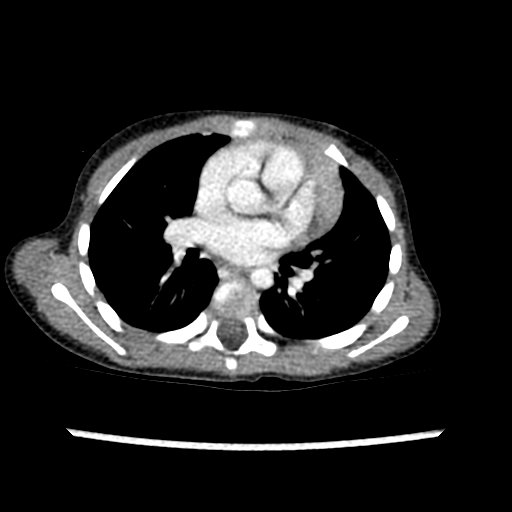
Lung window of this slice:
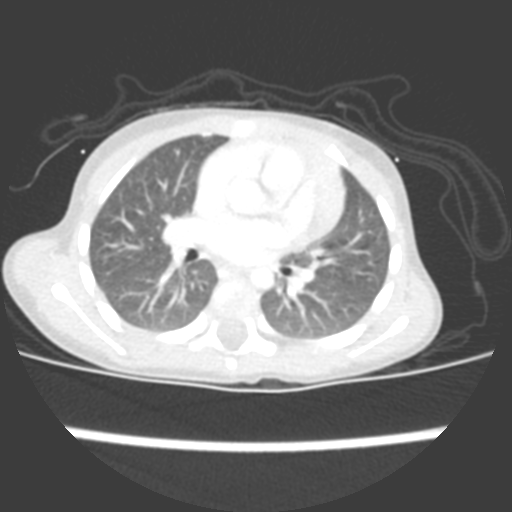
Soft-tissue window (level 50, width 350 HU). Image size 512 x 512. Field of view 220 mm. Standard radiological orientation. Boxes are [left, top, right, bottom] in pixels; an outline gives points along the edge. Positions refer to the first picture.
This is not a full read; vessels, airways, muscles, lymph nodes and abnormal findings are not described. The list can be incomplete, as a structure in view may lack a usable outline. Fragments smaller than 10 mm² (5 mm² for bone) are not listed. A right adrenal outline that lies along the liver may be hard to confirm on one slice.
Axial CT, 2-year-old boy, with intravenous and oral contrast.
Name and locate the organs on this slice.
Right lung: outline 193,134 218,134 227,140 204,161 191,211 180,217 168,217 162,238 169,247 175,267 193,248 200,258 213,265 217,282 206,306 186,325 168,330 137,327 116,312 96,282 89,260 91,225 112,191 141,159 170,140; about 30.7 cm² on this slice
Heart: outline 258,141 280,144 299,154 313,181 314,204 304,232 277,258 260,267 245,267 223,259 205,245 196,218 196,205 206,161 228,146; about 22.1 cm² on this slice
Spinal canal: [218, 319, 246, 346]
Esophagus: [232, 268, 251, 283]
Left lung: outline 344,172 353,176 370,195 385,225 389,241 385,279 367,310 348,327 324,335 284,333 266,318 261,305 262,296 273,289 287,308 292,300 300,314 305,314 298,295 306,291 306,285 314,279 318,268 334,260 320,244 344,211; [287, 254, 310, 266]; about 18.1 cm² on this slice
Thymus: outline 265,137 282,137 306,142 322,151 332,163 340,183 341,208 334,223 318,236 310,236 317,199 317,182 312,170 297,149; about 4.4 cm² on this slice
Skeleton: outline 56,283 60,283 66,288 72,299 86,317 97,328 122,348 124,353 119,353 111,345 101,338 81,318 74,309 54,296 51,291 51,288; [78, 224, 89, 254]; [79, 263, 94, 294]; [97, 301, 120, 331]; outline 132,159 134,159 134,161 131,166 107,196 100,202 99,199 104,188 110,180; outline 202,313 206,316 205,327 200,332 196,333 185,341 180,343 168,343 158,339 157,337 161,334 179,330 186,327 191,324; [189, 321, 222, 350]; [215, 283, 237, 300]; [226, 359, 236, 369]; [233, 121, 253, 135]; outline 246,318 251,318 253,320 255,330 262,339 272,343 275,346 275,350 271,355 265,355 256,351 249,351 246,353 235,353 248,338 248,331 245,322; [258, 316, 271, 332]; outline 362,324 365,327 360,335 351,343 340,348 326,348 322,346 319,341; [325, 144, 346, 165]; outline 401,316 406,316 408,319 408,322 403,329 375,343 371,347 353,357 349,355 349,353 353,350 365,346 377,339 386,332 392,324; [373, 282, 393, 312]; [377, 196, 395, 230]; [389, 245, 401, 273]
Outer skin contour: outline 187,110 243,110 302,116 337,126 376,147 399,177 414,244 437,295 439,320 429,340 399,361 356,375 316,382 218,383 115,371 87,361 49,338 25,313 5,284 1,275 4,259 18,243 61,219 82,169 105,141 145,118